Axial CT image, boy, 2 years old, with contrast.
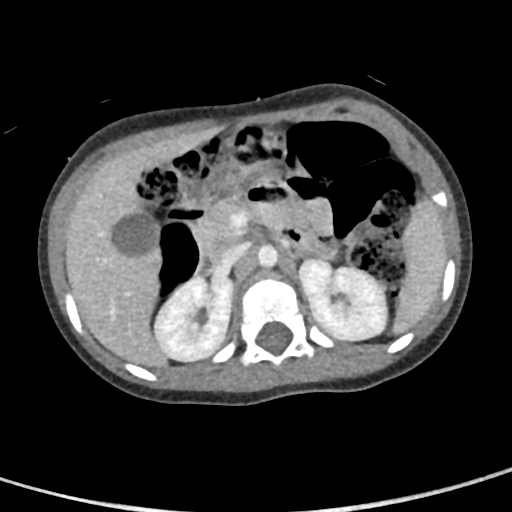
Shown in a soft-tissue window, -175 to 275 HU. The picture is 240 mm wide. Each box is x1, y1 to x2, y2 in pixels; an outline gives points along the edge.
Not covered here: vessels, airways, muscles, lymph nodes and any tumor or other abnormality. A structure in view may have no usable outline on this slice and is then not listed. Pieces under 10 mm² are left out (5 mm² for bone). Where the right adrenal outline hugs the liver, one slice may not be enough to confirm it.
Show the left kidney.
Outline [307, 259, 322, 260, 334, 269, 354, 268, 371, 276, 383, 291, 388, 306, 388, 322, 382, 333, 358, 341, 342, 341, 327, 333, 314, 318, 300, 280, 300, 266].
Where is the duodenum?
Outline [181, 205, 202, 205, 209, 208, 203, 217, 202, 226, 205, 232, 220, 246, 221, 253, 215, 266, 207, 277, 197, 275, 201, 263, 202, 251, 192, 227, 184, 220, 168, 219, 166, 217, 167, 213, 172, 208].
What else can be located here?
- Spinal canal: outline [274, 322, 284, 324, 288, 327, 292, 335, 291, 342, 289, 345, 284, 350, 278, 353, 270, 353, 266, 351, 262, 348, 258, 341, 258, 337, 262, 328, 265, 325]
- Liver: outline [212, 128, 218, 130, 186, 149, 140, 169, 131, 185, 137, 207, 120, 213, 108, 226, 107, 243, 115, 253, 129, 259, 142, 258, 154, 252, 159, 257, 156, 295, 147, 328, 166, 365, 158, 367, 129, 361, 110, 351, 95, 337, 74, 298, 65, 262, 65, 236, 72, 206, 86, 181, 108, 160, 137, 148]
- Gallbladder: outline [131, 211, 139, 211, 149, 216, 155, 222, 157, 230, 155, 247, 149, 253, 138, 257, 127, 257, 118, 253, 114, 250, 108, 240, 108, 230, 113, 221, 120, 215]
- Spleen: outline [424, 197, 432, 203, 439, 216, 445, 250, 444, 266, 437, 292, 426, 311, 408, 328, 393, 332, 398, 297, 407, 274, 404, 235]
- Stomach: outline [244, 122, 259, 124, 272, 131, 272, 161, 264, 167, 244, 174, 235, 187, 211, 192, 209, 190, 218, 169, 232, 154, 231, 144, 234, 134, 239, 125]
- Pancreas: outline [225, 199, 232, 199, 239, 202, 249, 212, 249, 216, 247, 217, 243, 213, 237, 213, 231, 216, 228, 220, 228, 224, 235, 234, 229, 242, 222, 243, 213, 238, 207, 232, 203, 222, 210, 210, 217, 203]
- Small intestine: outline [291, 176, 311, 179, 327, 197, 331, 212, 331, 232, 339, 243, 337, 257, 333, 261, 314, 256, 299, 257, 289, 241, 273, 237, 265, 231, 240, 200, 250, 186, 280, 184]
- Large intestine: outline [332, 119, 356, 120, 376, 127, 417, 180, 417, 204, 402, 236, 406, 269, 393, 316, 386, 293, 376, 279, 346, 262, 344, 246, 334, 236, 328, 196, 317, 182, 305, 174, 288, 175, 279, 183, 252, 183, 236, 198, 225, 197, 212, 205, 179, 203, 172, 206, 165, 213, 165, 219, 189, 225, 199, 246, 200, 261, 191, 277, 159, 301, 159, 227, 155, 219, 138, 206, 133, 185, 139, 172, 230, 127, 233, 132, 229, 156, 217, 167, 207, 192, 234, 190, 246, 175, 274, 162, 273, 124]
- Right kidney: outline [196, 277, 203, 278, 208, 288, 191, 312, 191, 318, 204, 324, 210, 320, 211, 304, 215, 294, 228, 279, 232, 281, 228, 325, 221, 345, 213, 354, 196, 361, 179, 361, 167, 356, 158, 345, 153, 331, 154, 321, 172, 294]
- Bones: x1=66 y1=294 x2=81 y2=331; x1=126 y1=364 x2=155 y2=380; x1=213 y1=343 x2=234 y2=362; outline [266, 279, 287, 284, 295, 293, 297, 312, 301, 315, 305, 328, 305, 341, 313, 349, 311, 356, 306, 353, 300, 356, 290, 355, 278, 364, 267, 359, 247, 364, 243, 362, 242, 358, 247, 349, 247, 342, 241, 330, 244, 322, 243, 298, 254, 284] with a hole [273, 319, 283, 322, 294, 335, 286, 350, 277, 357, 254, 343, 256, 334, 262, 325]; x1=310 y1=326 x2=332 y2=347; x1=388 y1=333 x2=412 y2=352; x1=433 y1=192 x2=446 y2=205; x1=443 y1=261 x2=454 y2=299
- Skin surface: outline [314, 84, 347, 84, 388, 102, 410, 118, 441, 149, 453, 168, 467, 204, 473, 253, 465, 300, 449, 334, 418, 365, 372, 387, 341, 393, 303, 393, 251, 405, 162, 403, 127, 393, 103, 379, 76, 354, 60, 332, 44, 297, 38, 272, 40, 218, 48, 195, 68, 159, 97, 130, 126, 116, 178, 106, 242, 102]